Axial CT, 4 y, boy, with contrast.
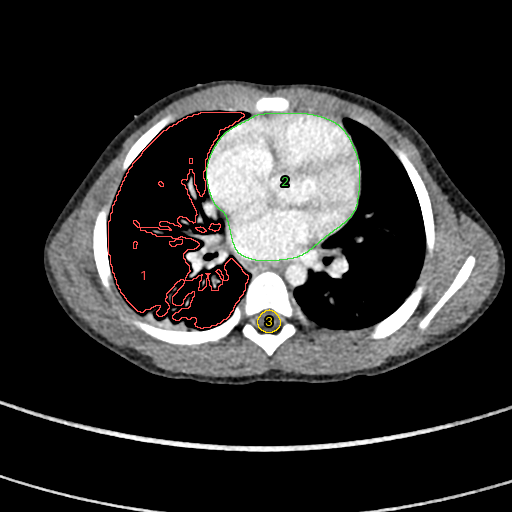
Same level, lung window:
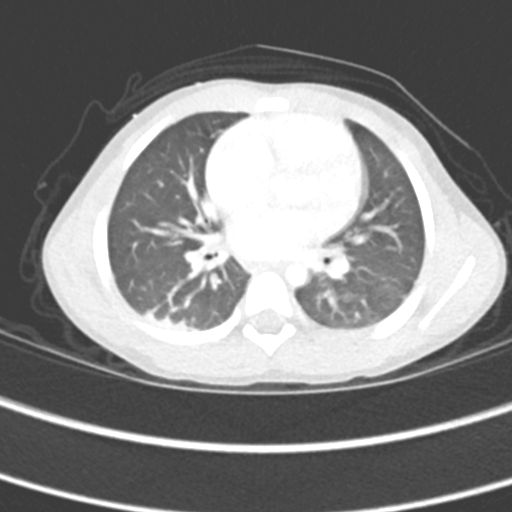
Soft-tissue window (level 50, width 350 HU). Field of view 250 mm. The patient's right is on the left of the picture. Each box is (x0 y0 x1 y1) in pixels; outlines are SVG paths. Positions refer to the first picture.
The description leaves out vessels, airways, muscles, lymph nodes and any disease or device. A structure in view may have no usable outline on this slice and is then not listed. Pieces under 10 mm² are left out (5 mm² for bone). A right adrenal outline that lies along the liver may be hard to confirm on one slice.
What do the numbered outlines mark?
1: right lung
2: heart
3: spinal canal
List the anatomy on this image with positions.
- Spinal canal: (257 309 280 332)
- Right lung: outline M200 112H241L244 116L221 129L213 142L205 160L202 196L196 189L191 169L187 179L181 181L196 210L195 222L180 216L177 219L180 227L166 221L159 223L171 230L157 227L140 229L157 236L191 238L199 243L183 254L190 270L185 279L191 280L202 274L199 290L206 285L205 273H210L211 289H218L222 280L215 271L219 269L226 280L228 276L224 265L230 258L248 275L245 290L229 316L216 325L203 328L195 326L194 317L172 318L175 312L190 305L194 295L193 291L189 293L181 305L172 303V296L184 282L182 279L166 294L169 308L164 315L156 314L159 305L143 312L137 311L120 292L108 254V221L128 169L163 130Z; (195 226 206 232); (208 223 220 231)
- Left lung: outline M348 121L372 132L405 171L421 213L423 258L413 286L388 315L359 327H329L315 321L302 308L295 292L314 276L320 280H345V275L352 269L350 261L353 258L346 253V248L341 242L331 241L353 222L368 195L366 167L348 128Z with a hole M375 207L379 209L372 218L361 219L365 211Z with a hole M374 225H390L402 246L390 235L375 230Z with a hole M347 231L365 233L368 238L362 244H354L345 238Z with a hole M328 287L338 298V312L332 310L325 298L317 304L316 295Z
- Heart: outline M264 113H307L335 122L349 137L359 163L358 198L351 216L307 252L293 258L255 260L238 253L226 216L214 204L208 189L206 167L217 141L237 124Z
- Esophagus: (257 261 285 268)
- Bones: (93 212 109 286); outline M165 119H167L166 123L131 162L126 167H124V161L132 146L148 130Z; outline M237 308L239 310V318L225 335L216 340H210L197 344H178L165 341L148 333L137 323L146 324L155 328L165 330L201 332L211 330L222 325L234 315Z; outline M287 324L293 327L294 332L289 337L286 338L269 355L261 346L247 337L243 331L246 325H250L260 335L271 334L276 336Z; (246 272 291 316); (256 97 288 111); outline M419 288H421L420 297L414 310L405 322L389 335L380 338L374 337L373 335L378 325L394 313Z; outline M400 153H402L406 157L417 172L426 189L430 201L434 226V242L431 248L428 245L424 218L418 196L400 157Z; outline M470 256L473 257L474 264L467 279L440 307L426 326L422 328L420 326V323L448 290L458 272Z
- Skin surface: outline M221 80L334 87L373 100L411 125L488 224L501 246L505 274L487 309L455 338L397 369L332 383L217 385L161 377L138 367L82 330L57 300L46 275L44 249L52 226L96 160L132 119L174 92Z